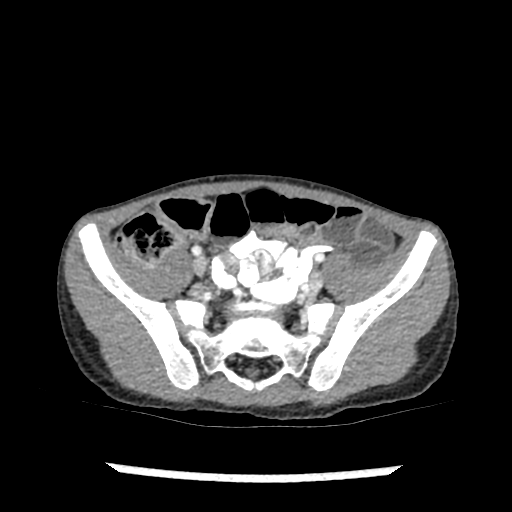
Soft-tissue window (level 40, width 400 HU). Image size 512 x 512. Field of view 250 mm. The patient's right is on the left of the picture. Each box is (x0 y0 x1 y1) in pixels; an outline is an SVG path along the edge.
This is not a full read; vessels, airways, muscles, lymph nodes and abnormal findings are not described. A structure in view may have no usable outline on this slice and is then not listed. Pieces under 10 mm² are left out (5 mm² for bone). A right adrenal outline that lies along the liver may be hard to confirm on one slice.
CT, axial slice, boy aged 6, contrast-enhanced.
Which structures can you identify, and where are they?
- Large intestine: outline M171 196L201 198L212 203L206 220V237L199 240L194 233H180L181 243L168 252L158 265L151 268L135 263L117 252L113 239L118 228L141 210L151 209L159 213L155 202Z; 10.6 cm²
- Small intestine: outline M256 187L330 204L360 207L393 232V250L380 268L369 272L356 268L344 250L316 253L308 281L298 286L291 302L282 305L258 299L242 285L223 289L214 283L211 274L212 259L220 251L212 243L208 228L214 199L219 193H240Z; 34.3 cm²
- Bones: outline M90 223L95 225L104 251L124 283L138 295L165 304L174 321L178 339L191 355L198 375L197 383L188 389L178 387L172 382L159 350L143 324L97 278L90 267L78 234Z; outline M177 300L195 301L204 306L203 326L200 329L211 338L221 334L234 321L249 317L269 318L288 334L302 338L309 333L308 321H302L307 306L331 303L334 309L323 332L316 335L319 342L310 351L299 375L287 372L274 383L261 389L254 386L249 390L230 381L221 370H206L197 347L188 335L197 328L183 322L176 308Z with a hole M236 351L251 356L276 354L285 364L275 375L254 385L224 366L222 360Z; (236 301 274 311); outline M422 231L432 234L436 242L419 277L365 329L350 350L334 383L325 390L315 389L308 383L314 363L328 346L345 307L366 300L383 289L400 270Z
- Skin surface: outline M234 174L287 177L322 184L422 218L439 228L447 240L454 263L458 318L448 361L426 390L404 401L355 409L322 419L281 421L129 405L103 393L82 373L66 344L57 303L58 263L74 224L98 208L187 180Z